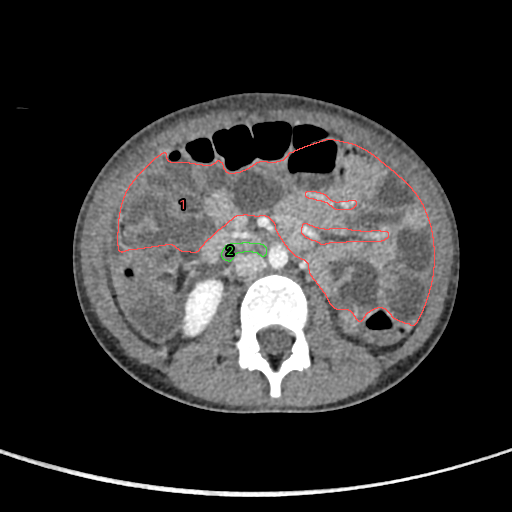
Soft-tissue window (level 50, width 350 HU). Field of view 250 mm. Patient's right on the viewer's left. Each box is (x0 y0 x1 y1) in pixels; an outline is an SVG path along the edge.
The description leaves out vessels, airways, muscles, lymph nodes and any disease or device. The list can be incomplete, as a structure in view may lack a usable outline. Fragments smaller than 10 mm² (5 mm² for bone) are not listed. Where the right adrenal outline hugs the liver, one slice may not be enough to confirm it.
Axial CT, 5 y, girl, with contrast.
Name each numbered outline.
1: small intestine
2: duodenum
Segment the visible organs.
- Duodenum: outline M242 242L263 244L266 247V254L264 256H261L256 252L244 251L236 253L230 261L222 258L221 252L225 245L230 243Z
- Small intestine: outline M325 139L352 143L367 150L401 177L423 204L432 231L434 267L425 305L414 325L393 318L381 307L368 312L361 321L347 309L334 308L310 275L308 264L287 248L274 223L264 215L235 216L196 252L181 251L171 244L118 250V218L125 192L136 176L161 153L165 152L171 162L210 165L219 160L227 172L234 173L259 161L282 160L289 152Z with a hole M307 191L322 193L335 202L354 200L356 204L350 209H336L327 202L307 197Z with a hole M304 223L324 229L386 231L388 236L380 241L321 244L301 232Z
- Large intestine: outline M160 247H171L180 256L176 269L184 283V304L175 334L167 341L155 342L141 335L122 311L114 286L111 261L119 254Z; outline M272 120L315 124L325 128L330 135L291 149L280 159H258L235 171H229L218 157L211 163L174 161L168 157L169 153L181 144L216 130Z; outline M379 309L385 311L394 321L407 326L408 332L402 340L390 345H376L363 341L360 338V325L370 313Z
- Right kidney: outline M209 279H218L222 282L223 292L221 300L205 329L196 336L186 337L182 330V322L185 313V301L190 290L197 282Z
- Left kidney: (338 311 358 334)
- Bones: outline M270 275L283 276L296 283L306 302L305 321L301 330L308 348L309 365L285 374L280 381V394L277 397L270 394V382L261 370H250L240 365L237 345L242 332L241 307L244 298L257 280Z with a hole M271 323H279L289 328L297 338L292 347L293 353L276 373L258 353L259 346L255 338V333L261 327Z
- Skin surface: outline M245 92L308 96L344 106L375 120L405 141L422 158L441 184L451 205L459 242V274L447 324L430 352L407 376L360 403L304 413H231L187 405L157 393L125 372L98 343L80 307L72 262L74 230L82 202L107 160L133 134L170 112L205 100Z